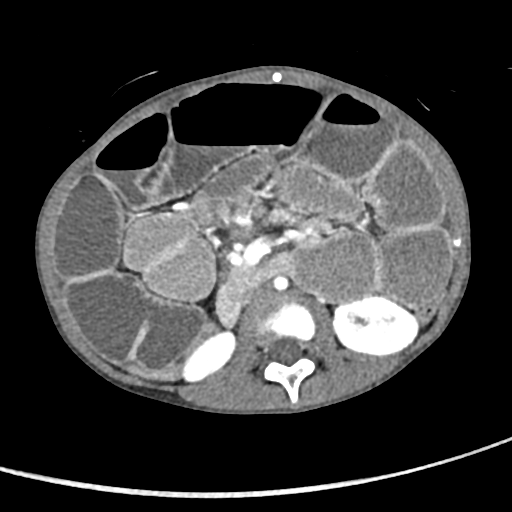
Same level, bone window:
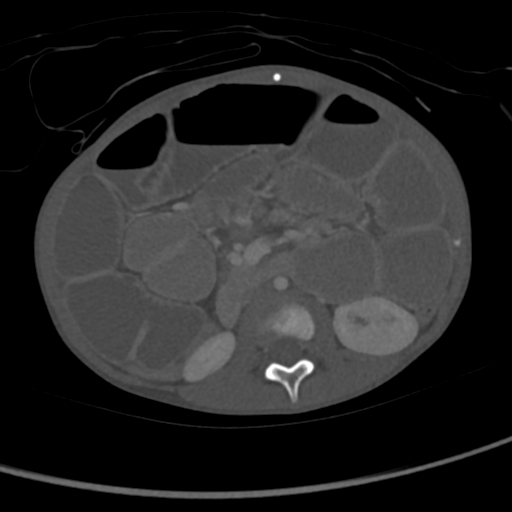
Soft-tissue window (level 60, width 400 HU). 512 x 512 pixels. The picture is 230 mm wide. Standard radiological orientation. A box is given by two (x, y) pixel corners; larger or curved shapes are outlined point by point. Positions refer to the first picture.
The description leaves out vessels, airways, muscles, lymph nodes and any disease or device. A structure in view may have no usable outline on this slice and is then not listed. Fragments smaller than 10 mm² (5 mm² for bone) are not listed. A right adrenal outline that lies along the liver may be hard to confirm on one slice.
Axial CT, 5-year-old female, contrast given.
Anatomy:
| Organ or tissue | Where |
|---|---|
| Small intestine | outline (224, 80) (287, 82) (323, 90) (342, 90) (386, 111) (395, 120) (398, 131) (422, 148) (439, 180) (445, 199) (440, 223) (451, 242) (449, 277) (431, 299) (414, 308) (379, 292) (332, 301) (303, 290) (291, 276) (294, 248) (347, 230) (378, 235) (387, 231) (376, 222) (375, 209) (367, 201) (362, 203) (359, 215) (350, 222) (281, 202) (275, 193) (275, 179) (293, 161) (292, 153) (283, 149) (276, 154) (270, 170) (238, 214) (201, 227) (213, 251) (216, 276) (210, 293) (197, 303) (205, 310) (207, 318) (192, 344) (170, 364) (156, 370) (130, 360) (111, 363) (84, 338) (66, 307) (51, 258) (52, 233) (58, 210) (74, 180) (90, 169) (95, 155) (112, 137) (149, 112) (165, 108) (209, 84) |
| Large intestine | outline (211, 321) (214, 321) (217, 324) (215, 331) (191, 351) (183, 363) (179, 376) (175, 380) (167, 382) (148, 379) (127, 371) (123, 368) (123, 364) (126, 362) (134, 364) (148, 371) (159, 371) (167, 368) (192, 347) (206, 325); (415, 290)-(446, 324) |
| Right kidney | outline (224, 331) (230, 332) (233, 335) (235, 342) (233, 350) (227, 360) (221, 366) (200, 379) (193, 381) (185, 379) (182, 374) (183, 369) (193, 352) (206, 340) |
| Duodenum | outline (283, 252) (286, 252) (289, 257) (289, 269) (268, 277) (246, 292) (240, 299) (236, 322) (231, 328) (226, 328) (220, 321) (216, 305) (216, 299) (220, 287) (227, 282) (251, 275) |
| Pancreas | (229, 265)-(255, 278) |
| Spinal canal | (270, 339)-(300, 363) |
| Left kidney | outline (372, 297) (390, 300) (416, 319) (417, 333) (403, 349) (390, 354) (365, 353) (349, 348) (337, 336) (333, 327) (336, 308) |
| Skeleton | outline (302, 359) (306, 359) (312, 362) (313, 369) (300, 382) (297, 389) (297, 398) (293, 401) (282, 384) (277, 381) (268, 379) (264, 373) (266, 368) (271, 363) (276, 362) (285, 366) (291, 366); (266, 304)-(313, 339) |
| Outer skin contour | outline (262, 67) (315, 72) (380, 98) (413, 117) (441, 144) (459, 173) (469, 212) (470, 268) (462, 298) (442, 333) (400, 371) (368, 391) (318, 409) (267, 415) (213, 413) (130, 392) (84, 363) (64, 341) (52, 320) (40, 286) (35, 257) (36, 225) (44, 200) (59, 176) (81, 153) (147, 100) (173, 88) (222, 80) |